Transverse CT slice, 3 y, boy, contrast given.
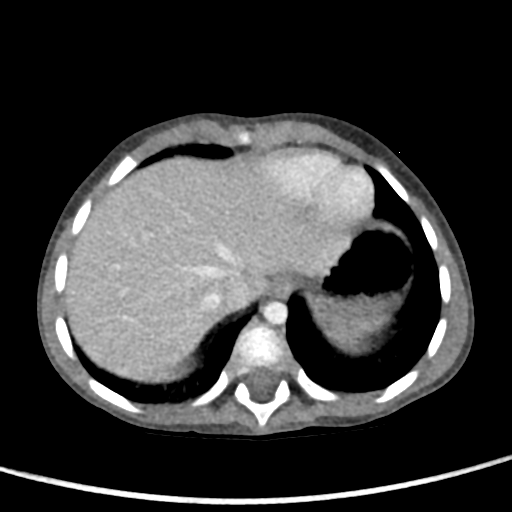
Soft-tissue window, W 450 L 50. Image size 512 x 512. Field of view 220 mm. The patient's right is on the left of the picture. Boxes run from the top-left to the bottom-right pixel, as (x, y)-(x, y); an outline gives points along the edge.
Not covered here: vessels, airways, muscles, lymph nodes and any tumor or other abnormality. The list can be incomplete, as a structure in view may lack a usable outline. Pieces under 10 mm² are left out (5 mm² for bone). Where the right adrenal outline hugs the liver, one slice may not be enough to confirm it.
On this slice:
| Organ or tissue | Where |
|---|---|
| Liver | outline (252, 151) (261, 153) (255, 168) (264, 186) (274, 196) (315, 223) (333, 229) (354, 228) (353, 232) (315, 276) (295, 270) (280, 272) (266, 282) (264, 293) (252, 300) (248, 299) (244, 281) (231, 284) (226, 290) (227, 313) (198, 343) (196, 363) (188, 374) (165, 382) (147, 383) (118, 375) (95, 362) (77, 342) (66, 311) (66, 287) (72, 254) (95, 208) (122, 182) (161, 160) (212, 160) |
| Right lung | outline (90, 367) (96, 372) (101, 373) (106, 378) (110, 378) (115, 382) (120, 382) (124, 386) (129, 386) (134, 390) (140, 390) (145, 394) (150, 393) (145, 395) (142, 399) (134, 399) (123, 395) (97, 379) (91, 372); (194, 147)-(226, 155); outline (240, 321) (242, 321) (241, 326) (235, 335) (233, 344) (231, 346) (231, 350) (225, 362) (219, 370) (217, 378) (209, 386) (204, 387) (201, 383) (201, 378) (206, 371) (206, 365) (212, 354) (211, 350) (216, 339) (227, 328) (234, 324) (237, 324) |
| Spinal canal | outline (256, 370) (267, 370) (274, 375) (276, 380) (274, 390) (269, 396) (265, 398) (259, 398) (253, 395) (247, 386) (248, 376) |
| Heart | outline (281, 148) (323, 150) (359, 166) (368, 175) (373, 188) (374, 202) (369, 219) (351, 227) (326, 225) (274, 193) (260, 176) (258, 162) (266, 154) |
| Esophagus | (268, 274)-(293, 298) |
| Left lung | outline (371, 171) (376, 172) (402, 200) (427, 241) (437, 270) (439, 311) (423, 352) (402, 375) (380, 387) (373, 387) (364, 380) (368, 387) (365, 389) (345, 389) (317, 381) (306, 372) (290, 346) (288, 319) (290, 307) (297, 301) (303, 307) (307, 331) (326, 358) (322, 374) (326, 373) (329, 362) (345, 368) (348, 375) (354, 368) (370, 368) (375, 364) (383, 369) (386, 356) (406, 334) (406, 311) (416, 294) (418, 282) (420, 246) (400, 224) (376, 213) (376, 184); outline (405, 269) (407, 269) (407, 274) (405, 278) (392, 287) (386, 286) (376, 289) (358, 289) (356, 291) (353, 289) (346, 289) (343, 291) (337, 291) (333, 287) (328, 287) (326, 285) (326, 282) (332, 275) (333, 270) (342, 273) (366, 272) (372, 275) (379, 275) (387, 271) (400, 272) |
| Stomach | outline (376, 221) (398, 229) (411, 247) (413, 274) (404, 299) (388, 320) (370, 329) (338, 332) (320, 327) (310, 312) (309, 300) (314, 286) (353, 235) (364, 225) |
| Spleen | outline (385, 324) (388, 325) (385, 339) (374, 349) (359, 353) (351, 353) (340, 349) (332, 344) (323, 334) (325, 331) (333, 334) (342, 335) (357, 334) (374, 330) |
| Bones | (55, 255)-(67, 291); (56, 317)-(72, 357); (72, 201)-(90, 233); outline (90, 380) (93, 380) (118, 394) (138, 411) (130, 411) (124, 409) (104, 399) (91, 388) (89, 383); (108, 156)-(136, 184); outline (222, 372) (225, 372) (228, 379) (224, 388) (207, 402) (194, 405) (194, 403) (197, 400) (207, 393) (215, 385) (220, 378); outline (282, 381) (286, 383) (289, 394) (286, 400) (272, 411) (265, 423) (262, 425) (258, 421) (255, 414) (247, 406) (240, 402) (235, 395) (236, 389) (239, 384) (242, 383) (246, 387) (249, 394) (249, 399) (252, 402) (257, 404) (267, 404) (274, 400) (275, 393); outline (261, 326) (271, 330) (276, 336) (279, 337) (285, 352) (283, 358) (278, 362) (262, 363) (251, 367) (245, 363) (245, 360) (242, 357) (242, 352) (238, 345) (241, 337) (246, 332); (298, 369)-(335, 400); outline (414, 371) (417, 373) (416, 377) (405, 389) (383, 402) (378, 402) (376, 400) (384, 394) (389, 386) (410, 372); outline (379, 167) (384, 168) (400, 184) (407, 195) (407, 200) (402, 198) (397, 193) (379, 170); (422, 218)-(437, 248); (429, 319)-(446, 356); (440, 266)-(450, 301) |
| Skin surface | outline (283, 112) (324, 114) (363, 129) (394, 153) (431, 195) (457, 242) (471, 290) (473, 336) (459, 369) (434, 391) (379, 419) (352, 427) (305, 429) (253, 439) (220, 439) (153, 431) (125, 421) (85, 399) (62, 378) (50, 361) (40, 336) (36, 305) (46, 248) (73, 193) (113, 148) (154, 124) (195, 113) (251, 116) |